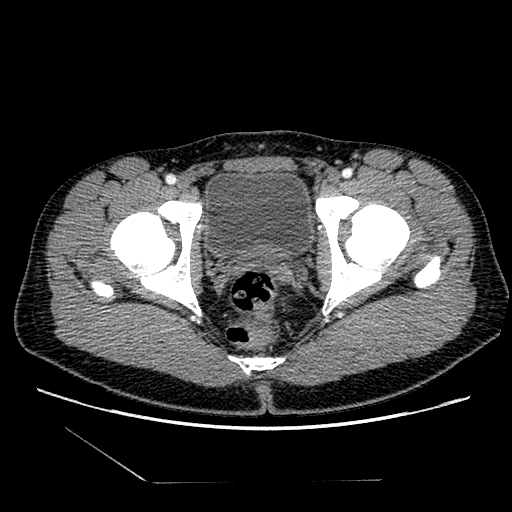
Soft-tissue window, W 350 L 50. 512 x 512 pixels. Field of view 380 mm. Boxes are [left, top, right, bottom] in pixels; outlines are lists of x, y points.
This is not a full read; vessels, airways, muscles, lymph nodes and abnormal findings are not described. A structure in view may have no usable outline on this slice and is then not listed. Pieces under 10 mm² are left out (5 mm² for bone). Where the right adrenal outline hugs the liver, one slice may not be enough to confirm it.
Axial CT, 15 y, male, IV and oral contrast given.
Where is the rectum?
Outline 247,271 265,272 276,286 273,312 279,322 277,339 271,348 255,354 240,353 231,349 222,337 225,324 234,315 231,304 231,285 238,275; area 20.7 cm².
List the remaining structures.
- Bladder: outline 220,172 297,175 309,199 312,237 308,248 290,259 217,257 209,254 204,247 205,190 208,180; area 48.3 cm²
- Head of the right femur: [92, 282, 112, 296]; outline 139,212 157,216 161,220 165,235 174,244 174,252 168,263 158,271 145,275 139,275 129,269 111,247 112,234 117,226 128,216; area 17.2 cm²
- Head of the left femur: outline 376,204 386,206 397,212 409,228 406,243 393,261 381,270 359,264 350,256 346,248 346,240 353,233 353,216 364,207; outline 435,257 439,259 439,276 427,285 422,287 416,286 414,283 414,277; area 19.7 cm²
- Remaining bones: outline 170,200 195,203 201,207 201,215 193,231 189,252 189,273 200,311 199,314 174,299 148,289 140,280 142,276 158,272 168,264 175,265 180,256 182,250 180,225 158,213 159,207; outline 231,356 235,358 281,358 282,361 270,369 252,369 247,373 242,369 238,363 230,358; outline 333,196 349,196 359,204 358,210 354,214 348,214 337,225 337,242 345,261 347,263 355,261 364,268 377,270 381,273 381,276 377,281 348,296 327,314 324,314 323,309 331,282 332,264 326,229 316,212 316,201 319,198
- Body surface (skin): outline 270,130 394,146 439,160 456,171 471,188 483,210 493,250 509,290 501,325 493,341 447,373 404,395 361,409 298,419 221,419 159,409 86,383 34,357 21,345 14,328 14,310 32,237 44,206 63,183 90,166 122,154 173,148 230,132